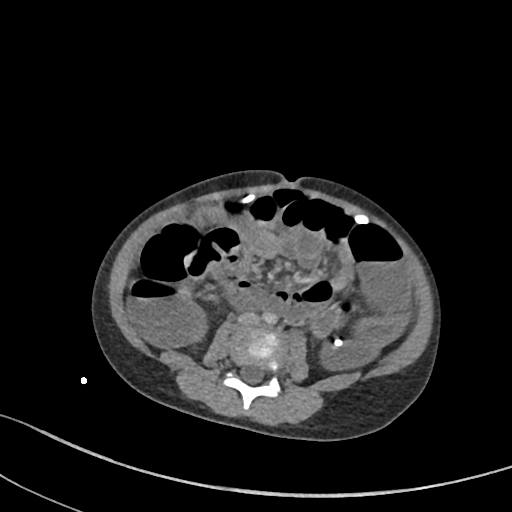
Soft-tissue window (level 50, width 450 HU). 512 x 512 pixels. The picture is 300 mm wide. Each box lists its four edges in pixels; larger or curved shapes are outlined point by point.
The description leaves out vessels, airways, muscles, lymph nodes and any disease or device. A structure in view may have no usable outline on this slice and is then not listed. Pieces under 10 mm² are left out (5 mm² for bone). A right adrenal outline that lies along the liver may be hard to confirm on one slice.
CT, axial slice, 3-year-old boy, contrast given.
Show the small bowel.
Outline (282, 187) (300, 189) (334, 202) (354, 216) (355, 223) (345, 239) (358, 292) (367, 313) (358, 314) (347, 329) (336, 329) (320, 339) (301, 319) (287, 319) (263, 310) (234, 310) (223, 299) (213, 304) (198, 299) (187, 269) (189, 258) (198, 249) (202, 231) (197, 224) (175, 217) (176, 214) (219, 201) (227, 214) (247, 215) (257, 224) (269, 224) (279, 212) (271, 191).
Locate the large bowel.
Outline (169, 219) (187, 221) (200, 230) (197, 248) (187, 258) (185, 269) (192, 283) (191, 296) (204, 310) (208, 330) (196, 343) (164, 349) (149, 344) (135, 331) (126, 311) (126, 294) (129, 284) (138, 277) (141, 244); left=221, top=193, right=278, bottom=223; outline (368, 221) (388, 230) (405, 252) (414, 286) (411, 322) (405, 334) (382, 348) (372, 361) (351, 369) (328, 371) (319, 362) (319, 350) (324, 339) (338, 330) (346, 332) (358, 316) (369, 313) (347, 242) (352, 228).
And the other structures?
- Bone: outline (228, 378) (236, 378) (247, 386) (253, 388) (265, 386) (274, 379) (276, 380) (279, 389) (275, 395) (256, 396) (250, 402) (249, 405) (245, 407) (243, 397) (240, 391) (225, 383) (225, 380); left=261, top=348, right=268, bottom=355
- Body surface (skin): outline (244, 170) (268, 170) (290, 180) (322, 178) (363, 194) (379, 205) (412, 238) (429, 263) (441, 308) (440, 335) (433, 368) (420, 394) (382, 428) (350, 439) (312, 441) (276, 437) (208, 421) (146, 397) (127, 383) (104, 355) (92, 320) (92, 292) (100, 264) (116, 237) (135, 217) (161, 199) (197, 182)